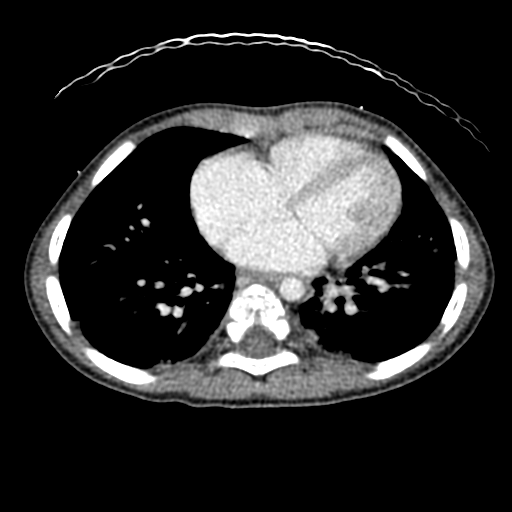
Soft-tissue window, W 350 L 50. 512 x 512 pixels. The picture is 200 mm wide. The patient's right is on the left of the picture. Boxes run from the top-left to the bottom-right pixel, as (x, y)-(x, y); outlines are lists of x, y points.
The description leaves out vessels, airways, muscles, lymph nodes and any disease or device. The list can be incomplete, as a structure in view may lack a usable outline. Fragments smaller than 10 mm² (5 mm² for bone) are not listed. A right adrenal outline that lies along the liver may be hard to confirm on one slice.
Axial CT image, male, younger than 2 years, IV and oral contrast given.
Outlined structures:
Spinal canal at (242, 328)-(274, 359). The right lung is at outline (179, 127) (199, 128) (241, 139) (204, 156) (193, 169) (188, 188) (189, 213) (198, 233) (220, 258) (233, 267) (232, 281) (215, 283) (212, 287) (231, 296) (219, 322) (193, 353) (181, 358) (161, 358) (146, 366) (131, 365) (108, 356) (94, 346) (85, 336) (80, 321) (71, 316) (60, 281) (60, 254) (72, 221) (94, 189) (145, 140) (164, 130) with a hole (195, 281) (205, 286) (202, 292) (187, 298) (176, 294) (181, 286) (192, 285) with a hole (157, 301) (183, 305) (184, 315) (179, 319) (161, 317) (154, 308). Left lung at outline (391, 155) (400, 159) (424, 183) (447, 221) (455, 249) (453, 285) (439, 320) (421, 341) (392, 357) (365, 360) (325, 344) (315, 329) (302, 322) (300, 310) (303, 304) (313, 299) (317, 302) (314, 310) (322, 315) (333, 314) (341, 308) (347, 316) (353, 316) (360, 310) (355, 298) (361, 294) (362, 285) (380, 294) (409, 287) (407, 282) (375, 275) (373, 271) (385, 269) (383, 262) (371, 265) (361, 262) (388, 237) (404, 206) (402, 182). The heart is at outline (301, 131) (345, 136) (384, 155) (399, 180) (401, 202) (398, 213) (372, 246) (335, 269) (309, 274) (276, 274) (238, 267) (213, 249) (200, 232) (190, 199) (194, 171) (203, 159) (214, 154) (236, 150) (265, 152) (279, 138). The esophagus is at (247, 270)-(269, 283). Skeleton at outline (51, 276) (57, 280) (67, 308) (69, 316) (67, 323) (69, 329) (68, 332) (59, 323) (48, 299) (46, 290) (46, 280); (49, 215)-(70, 262); outline (89, 349) (94, 350) (118, 363) (145, 372) (154, 379) (147, 383) (141, 384) (124, 381) (96, 365) (86, 352); outline (127, 142) (132, 144) (133, 146) (131, 150) (104, 177) (97, 183) (93, 184) (92, 182) (94, 176) (103, 163) (119, 147); outline (284, 351) (293, 354) (297, 358) (297, 361) (281, 365) (261, 374) (253, 374) (239, 367) (225, 366) (220, 364) (219, 362) (224, 355) (229, 353) (238, 354) (246, 358) (262, 359) (275, 356); (227, 284)-(288, 341); outline (423, 345) (429, 346) (426, 352) (418, 360) (401, 371) (388, 377) (379, 379) (375, 379) (369, 376) (377, 370) (378, 366) (382, 362) (395, 358); outline (388, 137) (391, 137) (398, 141) (413, 156) (423, 170) (425, 175) (424, 178) (416, 173) (387, 144) (386, 140); (442, 284)-(466, 331); (451, 219)-(469, 267). Outer skin contour at outline (299, 101) (341, 102) (386, 118) (420, 148) (466, 203) (489, 248) (493, 287) (481, 320) (464, 344) (438, 367) (405, 385) (369, 397) (308, 407) (220, 408) (151, 401) (102, 385) (66, 361) (46, 338) (32, 313) (25, 290) (24, 271) (36, 232) (80, 173) (122, 133) (175, 108) (198, 103) (270, 105).